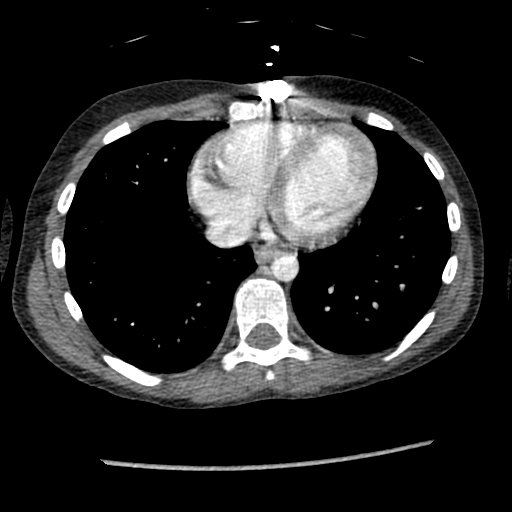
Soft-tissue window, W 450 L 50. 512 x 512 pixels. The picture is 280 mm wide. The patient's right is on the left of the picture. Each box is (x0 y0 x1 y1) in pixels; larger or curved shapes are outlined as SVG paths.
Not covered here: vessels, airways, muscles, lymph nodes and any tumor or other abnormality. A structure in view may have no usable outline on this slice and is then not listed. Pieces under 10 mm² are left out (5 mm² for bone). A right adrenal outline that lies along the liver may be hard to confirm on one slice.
Axial CT image, 10-year-old boy, contrast-enhanced.
On this slice:
Right lung: outline M166 120L220 122L223 125L196 147L187 163V217L194 231L217 248L237 250L242 246L248 247L255 268L235 288L225 327L211 352L191 367L164 372L143 369L126 361L103 344L91 330L68 280L64 233L78 183L97 153L149 124Z
Heart: outline M261 121L343 122L368 137L376 156L373 189L360 214L338 236L311 246L283 244L255 236L241 244L223 247L208 238L205 221L192 205L187 192L186 181L192 158L202 144L219 132Z
Spinal canal: (249 324 276 349)
Esophagus: (254 244 278 261)
Left lung: outline M361 123L395 133L421 157L445 201L449 253L433 301L406 333L376 351L340 353L318 343L302 326L294 310L291 290L300 271V254L335 245L360 223L368 211L378 180L379 165L375 145L360 128Z
Bones: (51 238 65 267); (58 184 74 212); (65 293 81 319); (103 122 130 142); outline M107 356L125 362L141 372L157 378L158 382L153 385H144L126 377L108 364L105 360Z; outline M253 279L273 282L282 290L287 312L286 339L306 351L305 360L286 356L269 365L245 360L230 368L225 366L224 358L235 350L242 340L237 322L236 297L240 288Z with a hole M266 321L281 335V342L267 350L248 346L243 339L254 325Z; (230 102 258 119); (368 113 392 128); outline M429 313H432L434 316L424 331L401 352L395 353L408 334Z; (424 153 443 178); (442 256 457 282); (447 203 460 230)
Skin surface: outline M289 75L342 76L381 86L418 107L445 137L473 189L483 235L481 301L465 334L451 348L424 365L365 387L308 399H269L207 409H177L120 397L88 385L50 362L29 340L14 314L11 280L0 270L1 223L14 221L22 213L41 170L70 124L101 98L135 86L178 79L243 84Z